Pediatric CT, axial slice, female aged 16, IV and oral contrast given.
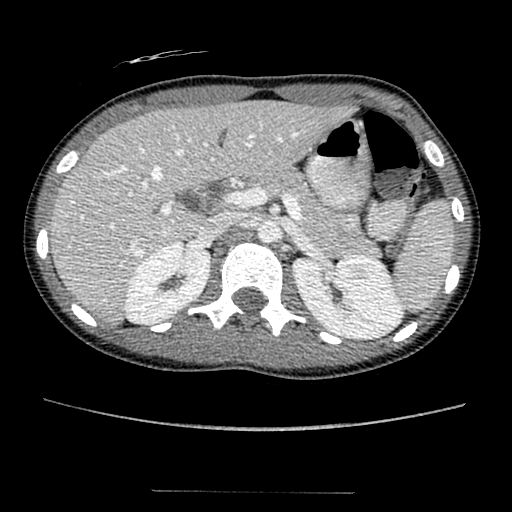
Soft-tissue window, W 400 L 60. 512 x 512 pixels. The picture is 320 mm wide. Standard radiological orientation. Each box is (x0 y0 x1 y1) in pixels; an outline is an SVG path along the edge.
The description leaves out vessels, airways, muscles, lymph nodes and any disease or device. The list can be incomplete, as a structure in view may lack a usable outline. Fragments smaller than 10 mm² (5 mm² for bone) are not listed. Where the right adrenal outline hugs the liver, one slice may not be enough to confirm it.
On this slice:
[{"structure": "liver", "location": ["outline M247 100L309 106L345 105L356 109L326 131L303 157L290 165L262 174L182 185L175 193V201L183 211L201 218L195 234L162 245L133 269L123 291V318L120 323H108L94 315L66 288L54 267L50 251L49 232L54 204L68 174L100 134L140 114L162 108L210 106Z"]},
{"structure": "right kidney", "location": ["outline M175 241L182 243L184 251L204 249L209 253L210 268L203 289L191 302L162 321L150 325L132 323L124 314L126 291L132 274L154 252Z"]},
{"structure": "gallbladder", "location": ["(177 187 203 214)"]},
{"structure": "spinal canal", "location": ["(233 286 265 311)"]},
{"structure": "pancreas", "location": ["outline M292 167L300 171L314 197L326 209L334 213L347 230L360 233L372 240L378 245L382 254L379 257L369 254L341 257L326 255L305 236L301 225V209L291 194L257 189L249 182L254 176L272 174Z"]},
{"structure": "left kidney", "location": ["outline M360 255L375 258L385 266L402 309L399 323L387 334L374 339L344 337L326 329L302 301L293 276L292 265L297 258L318 262L325 276L331 279L338 262Z"]},
{"structure": "stomach", "location": ["outline M350 118L356 119L361 129L371 183L367 201L362 209L339 212L326 207L315 196L306 177L305 164L317 143L335 126Z"]},
{"structure": "small intestine", "location": ["outline M398 199L404 202V217L393 235L384 240L373 239L361 230L346 227L338 216V214H360L363 216L371 204L376 200L380 202H387Z"]},
{"structure": "large intestine", "location": ["outline M364 106L376 108L398 121L409 133L425 165L426 178L419 188L415 215L394 259L387 255L386 246L406 217L407 203L401 197L384 199L377 192L372 158L361 122L360 112Z"]},
{"structure": "spleen", "location": ["outline M436 196L446 200L451 211V258L431 300L420 311L413 312L403 305L398 296L394 273L418 212L427 200Z"]},
{"structure": "bones", "location": ["(36 229 48 258)", "outline M72 151L75 152L77 155L75 163L68 170L58 172L56 169L59 163L66 155Z", "outline M72 304L79 306L89 314L96 324L93 326L81 320L73 312L71 308Z", "(151 322 171 332)", "outline M242 243L263 246L273 253L282 271L280 302L290 313L304 318V322L290 319L282 326L279 333L274 335L268 325L269 322L260 313L267 305L268 299L255 286H242L232 294L233 303L242 313L234 312L219 328L214 327L206 313H188L190 308L207 305L219 298L222 292V266L231 249Z", "(320 331 341 344)", "(393 322 416 341)", "(424 141 443 166)", "(445 265 459 293)", "(451 198 463 221)"]},
{"structure": "skin surface", "location": ["outline M198 74H357L389 82L404 90L420 105L461 162L475 195L480 220L479 251L469 289L450 321L422 349L379 369L310 381L279 379L240 369L160 371L94 349L74 335L49 309L30 276L23 248L26 207L46 159L75 125L108 100L140 86Z"]}]